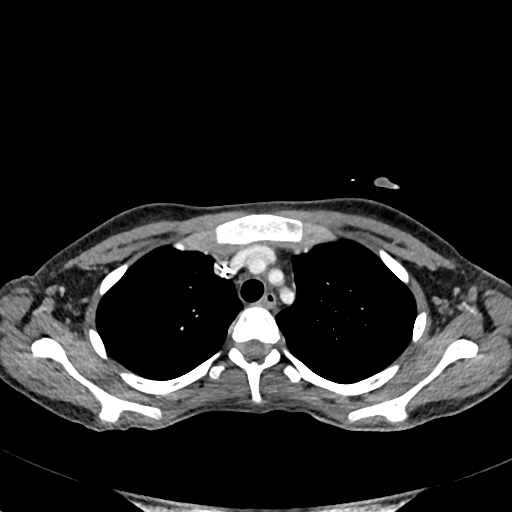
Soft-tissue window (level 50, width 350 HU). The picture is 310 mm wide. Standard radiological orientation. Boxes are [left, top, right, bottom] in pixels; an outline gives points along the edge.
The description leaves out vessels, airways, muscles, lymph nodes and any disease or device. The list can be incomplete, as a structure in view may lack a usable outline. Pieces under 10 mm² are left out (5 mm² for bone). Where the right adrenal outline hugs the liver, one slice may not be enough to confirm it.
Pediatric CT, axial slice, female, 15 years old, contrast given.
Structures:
Vertebral canal: [243, 340, 266, 360]
Right lung: outline 165,246 180,252 198,252 211,258 211,270 233,285 241,308 227,326 221,346 212,355 176,377 153,379 129,369 108,352 96,326 96,313 100,301 129,268 147,254
Left lung: outline 343,240 354,242 375,255 415,301 411,338 404,349 382,369 350,383 339,383 314,372 292,353 278,326 278,315 294,303 298,294 293,258 307,254 320,244
Thymus: [242, 241, 276, 248]
Esophagus: [260, 292, 276, 309]
Bone: outline 43,338 49,338 57,342 74,369 82,377 101,390 124,401 157,408 160,411 159,415 152,417 138,411 123,409 114,421 102,419 100,417 102,404 87,386 72,376 59,361 51,357 39,357 33,354 31,349 32,344; [89, 330, 105, 358]; outline 124,265 126,266 126,268 123,274 109,288 103,293 101,293 100,287 104,279 110,273; outline 216,354 218,355 211,362 207,371 202,376 166,394 154,394 141,391 126,382 121,375 123,373 127,373 146,380 153,381 173,380 190,372; [176, 244, 185, 251]; [210, 366, 223, 377]; [216, 214, 301, 243]; outline 232,348 238,350 244,360 249,364 254,362 258,365 261,365 265,361 266,356 273,349 275,349 279,354 278,360 275,363 265,367 259,374 258,401 253,399 246,370 235,363 229,356 230,350; [232, 307, 279, 343]; outline 285,351 316,375 330,382 342,385 355,384 393,366 397,366 397,369 388,380 376,388 359,394 344,395 316,385 301,376 296,382 292,381 284,370 288,366 296,371 297,368 286,355; outline 461,339 474,343 478,349 476,354 473,357 462,357 450,362 435,377 424,384 404,406 406,416 403,419 392,421 380,414 353,420 349,417 351,412 394,399 409,391 434,370 447,348 456,340; outline 381,251 386,253 405,270 408,277 407,281 402,280 388,267 380,255; [413, 313, 426, 341]
Body surface (skin): outline 348,196 370,198 396,208 433,231 473,263 510,282 510,383 459,413 399,431 354,431 298,413 236,411 210,411 159,429 95,431 56,415 1,382 1,285 34,272 70,243 115,215 155,202 214,206